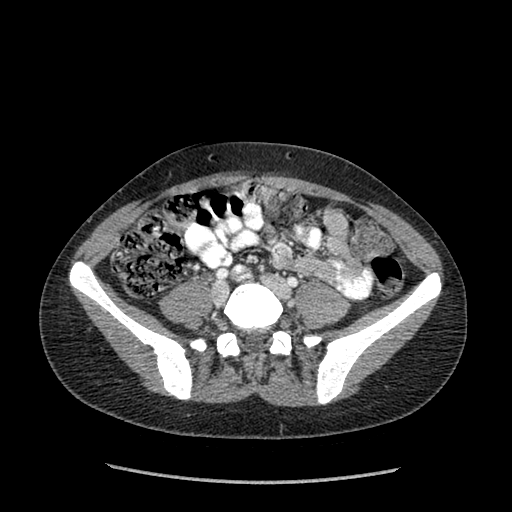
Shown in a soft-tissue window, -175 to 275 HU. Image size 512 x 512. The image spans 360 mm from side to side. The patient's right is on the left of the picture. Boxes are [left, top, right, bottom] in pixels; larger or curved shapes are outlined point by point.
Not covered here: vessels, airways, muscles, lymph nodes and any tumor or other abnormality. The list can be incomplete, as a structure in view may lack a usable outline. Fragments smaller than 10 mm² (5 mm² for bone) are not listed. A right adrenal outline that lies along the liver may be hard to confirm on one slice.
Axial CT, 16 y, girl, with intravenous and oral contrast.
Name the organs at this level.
Small intestine and large intestine.
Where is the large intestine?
Outline 203,190 213,192 200,203 182,232 186,249 201,264 199,272 155,300 144,301 129,296 110,266 110,257 118,240 135,226 145,212 161,201; outline 247,182 258,182 305,196 313,208 315,219 310,224 296,222 276,233 268,231 265,228 267,220 264,209 242,191 243,185; outline 363,214 371,217 391,238 399,255 404,276 403,284 391,299 381,299 370,267 354,256 351,250 350,235 353,223.
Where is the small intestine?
Outline 219,192 235,192 256,203 263,217 261,233 281,238 294,256 308,250 296,239 294,226 314,226 325,234 324,210 339,208 347,222 347,248 371,274 369,295 351,300 319,278 274,268 269,246 264,242 232,255 235,262 251,269 253,279 233,281 230,270 224,265 213,270 208,268 189,249 184,233 204,201.
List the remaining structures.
Bones: outline 76,262 82,262 90,268 108,297 126,315 144,327 172,339 184,349 191,372 191,388 188,398 180,399 163,386 163,380 157,368 157,355 151,345 143,343 107,310 71,284 70,271; [190, 339, 205, 351]; [217, 332, 239, 356]; [224, 284, 282, 330]; [270, 331, 291, 354]; [304, 336, 321, 347]; outline 434,272 439,276 441,284 439,293 369,345 350,368 341,391 329,401 320,403 317,396 318,368 327,352 328,344 340,337 360,332 386,316
Skin surface: outline 224,140 292,144 348,160 396,193 443,241 463,281 467,333 452,374 422,407 386,425 327,437 300,440 190,437 143,429 97,411 78,400 56,377 40,340 38,312 48,273 66,243 99,206 154,162 191,145